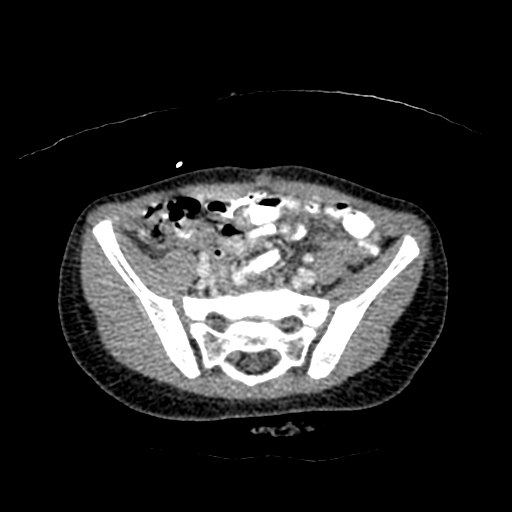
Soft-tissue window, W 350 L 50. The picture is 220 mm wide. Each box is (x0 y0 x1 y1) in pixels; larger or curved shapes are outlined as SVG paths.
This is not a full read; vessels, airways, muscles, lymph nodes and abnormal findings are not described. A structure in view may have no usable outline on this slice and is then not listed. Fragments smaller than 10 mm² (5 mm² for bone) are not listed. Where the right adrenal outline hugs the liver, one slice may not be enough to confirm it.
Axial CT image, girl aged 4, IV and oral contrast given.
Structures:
[{"structure": "large intestine", "location": ["outline M178 193L189 194L202 200L205 217L203 219L183 218L179 220L173 227L172 246L162 253H155L147 248L135 235L133 228L136 217L150 201Z", "outline M321 232L333 233L349 239L361 250L364 256L363 259L358 263L351 264L330 251L319 248L313 243L312 240L317 234Z"], "area": "6.6 cm²"},
{"structure": "small intestine", "location": ["outline M255 189L315 202L343 201L353 205L372 221L380 233L377 254L369 258L363 248L347 235L310 224L297 239L274 242L279 247V257L266 273L228 286L219 278L209 254L199 247L182 244L177 230L184 222L205 220L208 216L207 200L238 196Z"], "area": "18.6 cm²"},
{"structure": "bones", "location": ["outline M104 220L111 222L119 249L140 281L151 292L172 301L199 371L195 377H188L170 359L140 299L104 253L93 232L95 226Z", "outline M280 289H287L305 299L318 298L329 303L324 320L313 328L315 335L302 362L290 366L276 377L253 385L234 379L219 364L207 367L199 344L190 331L192 324L201 322L222 334L236 322H268L287 335L298 332L305 324L295 314L275 320L258 315L230 319L213 310L202 320L192 319L185 312L184 302L188 299L208 302L227 296L238 298Z with a hole M266 347L275 348L282 358L261 376H246L223 361L229 352L236 349L256 351Z", "outline M407 235L414 240L419 250L417 255L369 303L331 370L323 377L313 378L308 373L312 356L327 331L336 308L358 297L381 276L395 258Z"]},
{"structure": "skin surface", "location": ["outline M275 165L313 168L400 198L420 208L434 223L447 262V308L440 334L414 377L403 390L383 403L330 413L286 432L235 419H165L134 410L113 398L78 364L60 324V265L68 237L80 214L104 196L184 172L216 166Z"]}]